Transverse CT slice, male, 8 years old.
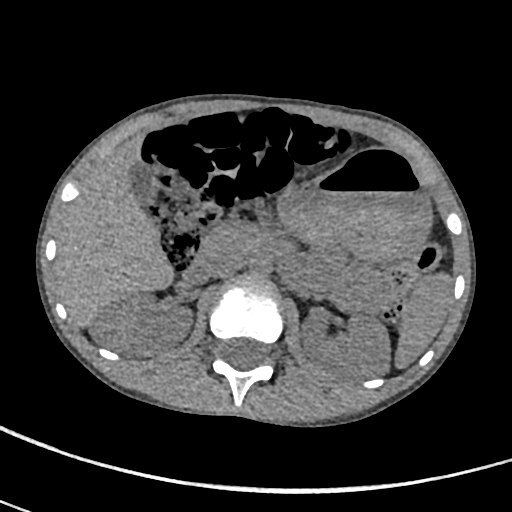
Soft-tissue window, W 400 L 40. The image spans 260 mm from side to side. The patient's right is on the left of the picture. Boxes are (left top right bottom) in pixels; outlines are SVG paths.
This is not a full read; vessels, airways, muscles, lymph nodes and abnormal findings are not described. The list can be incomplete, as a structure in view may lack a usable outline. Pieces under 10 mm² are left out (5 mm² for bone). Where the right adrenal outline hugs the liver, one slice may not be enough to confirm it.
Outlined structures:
The liver is at outline M134 136L135 153L126 171V182L172 272L173 281L160 290L133 289L108 300L81 329L70 317L62 296L58 265L60 237L72 202L84 184L113 150Z. Right kidney: outline M135 292L155 296L156 304L164 310L171 306H183L191 311L193 323L179 344L153 357L135 358L104 347L91 338L89 327L96 315L111 302Z. Small intestine: outline M259 106L286 108L318 118L332 125L337 135L338 155L301 174L284 146L268 145L262 150L257 159L255 178L260 189L273 197L277 219L274 227L228 216L238 198L237 183L228 172L212 173L204 185L195 190L173 169L152 172L146 164L136 161L138 139L145 130L203 114Z; outline M311 246L361 262L389 266V294L376 315L360 311L342 312L324 299L330 287L331 273L324 258L308 249Z. Large intestine: outline M164 171L176 173L193 191L201 190L217 173L229 175L236 186L234 204L206 233L190 265L181 273L175 272L172 267L143 209V206L155 199L158 193L156 176Z; (257 146 296 195); (338 127 355 153); outline M429 240H436L441 245V263L435 269L423 273L417 278L409 293L398 329L393 333L380 317L391 292L390 267L392 264L410 261L418 257Z. Duodenum at outline M227 220L257 224L294 242L304 251L318 255L329 276L326 291L312 301H304L282 279L277 266L263 258H253L242 268L204 284L183 279L208 234Z. Spinal canal at (224 336 265 370). Stomach at outline M367 146H390L401 150L416 166L427 187L432 203L431 221L421 250L414 257L373 263L299 241L289 235L280 223L276 210L280 198L335 166L355 150Z. Left kidney: outline M355 314L377 318L387 332L390 365L387 372L380 377L355 380L334 375L312 362L304 349L301 326L307 316L321 318L325 323L324 335L334 337L343 332L349 318Z. Spleen at outline M437 271L446 272L452 279L451 299L446 317L429 346L413 363L400 369L395 365L394 360L410 297L420 278Z. Bones at (46 241 55 258); (57 305 65 316); (62 184 77 200); (101 350 115 359); outline M235 288L248 289L257 296L267 298L274 303L281 320V330L275 340L265 342L248 335L220 337L213 332L210 324L211 317L224 295Z; outline M219 360L240 372H247L261 366H268L271 369V374L267 379L255 381L247 389L241 401L238 404L234 399V395L228 379L223 374L216 371L214 368V363Z; (366 380 381 387); (421 352 432 364); (448 214 461 233); (455 277 463 296). The skin surface is at outline M202 94H244L279 101H312L376 112L410 129L434 154L459 196L469 221L475 254V287L465 325L452 350L438 369L410 394L364 419L324 427H295L240 417L184 413L139 401L113 389L91 373L62 343L44 309L36 277L38 230L54 186L79 152L122 118L159 102Z.